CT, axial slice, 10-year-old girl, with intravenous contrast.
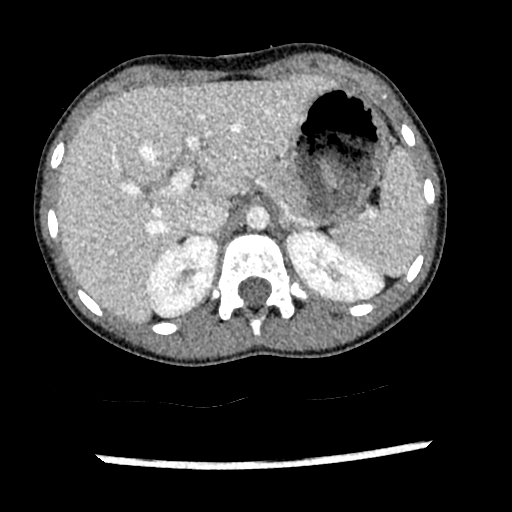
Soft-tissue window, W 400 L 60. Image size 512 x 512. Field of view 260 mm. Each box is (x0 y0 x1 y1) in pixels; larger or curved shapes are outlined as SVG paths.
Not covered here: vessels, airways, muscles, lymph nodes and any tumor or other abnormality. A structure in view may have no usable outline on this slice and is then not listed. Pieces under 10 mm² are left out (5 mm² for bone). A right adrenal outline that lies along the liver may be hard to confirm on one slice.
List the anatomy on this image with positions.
| Structure | Location |
|---|---|
| Liver | outline M304 75L328 77L340 83L311 99L271 163L229 203H205L190 212L185 232L155 259L147 272L144 295L150 317L144 321H133L104 309L78 281L62 241L58 218V188L64 158L70 142L87 117L102 104L145 86L273 81Z |
| Right kidney | outline M195 235L212 237L217 244V267L212 285L204 298L188 311L175 317H162L153 311L148 301L146 294L148 275L166 250L175 244H182L187 238Z |
| Spinal canal | outline M255 280H259L264 283L266 287V293L264 299L260 303L251 304L244 297V288L247 283Z |
| Pancreas | outline M277 160L286 170L300 202L319 222L317 227L310 230L299 231L282 229L279 225L280 213L278 208L254 186L255 181Z |
| Stomach | outline M337 87L353 90L372 105L386 128L388 147L379 177L363 207L345 221L327 224L300 196L284 151L311 102Z |
| Left kidney | outline M298 232H318L330 237L379 272L384 279L383 287L375 295L355 301H333L319 296L297 274L288 252L287 237Z |
| Spleen | outline M395 146H401L415 166L425 209V229L420 247L412 264L400 277H391L367 263L329 232L346 220L367 221L378 215L382 178L388 156Z |
| Bones | (47 210 58 237); (51 143 64 167); (78 290 101 315); (152 322 176 334); outline M245 235L266 236L272 240L279 248L289 285L295 282L305 293L304 298L290 293L293 312L289 317H283L280 308L275 304L266 303L271 293V284L264 277L257 275H250L238 284L237 293L243 304L235 307L227 319L220 316L221 295L214 297L213 292L215 289L220 291L218 283L226 248L234 239Z; (251 320 260 334); (350 304 372 316); (401 124 415 145); (407 255 423 281); (423 179 434 203) |
| Skin surface | outline M288 43L330 46L373 66L398 88L429 134L445 177L447 216L441 257L425 293L401 320L377 337L347 351L322 357L258 355L212 365H175L136 355L101 338L75 316L60 295L35 232L36 176L44 146L54 126L87 85L127 60L152 54H234Z |